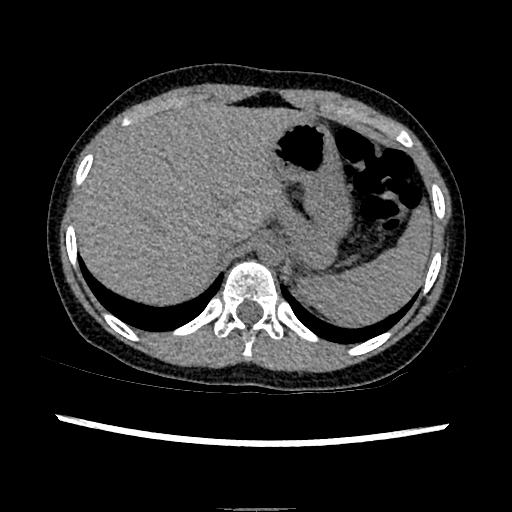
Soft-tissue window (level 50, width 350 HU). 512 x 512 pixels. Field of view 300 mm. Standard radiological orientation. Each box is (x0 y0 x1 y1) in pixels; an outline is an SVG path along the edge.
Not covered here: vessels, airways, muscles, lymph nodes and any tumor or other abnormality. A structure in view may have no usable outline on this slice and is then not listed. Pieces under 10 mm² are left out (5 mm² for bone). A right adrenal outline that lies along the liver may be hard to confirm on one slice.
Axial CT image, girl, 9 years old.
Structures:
Spinal canal: outline M246 300H253L260 304L262 307L263 313L257 321L247 323L238 317L236 313V308L241 302Z. The right lung is at outline M83 267L106 290L136 304L151 308H170L185 304L201 296L218 278L220 283L205 306L192 319L172 329L151 331L131 325L107 309L90 288L84 277Z. The left lung is at outline M284 289L304 310L312 316L326 324L345 330H358L368 326H373L399 312L406 306L407 309L388 329L360 341L340 343L338 341L327 339L307 327L296 316L290 302L283 293Z. The liver is at outline M190 106L292 109L311 114L315 119L291 123L273 139L269 155L284 186V192L275 200L273 214L252 233L221 253L213 272L194 294L169 304L144 303L117 293L87 266L77 240L78 203L96 157L114 136L157 114Z. Spleen at outline M424 202L429 207L431 220L427 258L417 287L399 307L369 323L347 324L324 315L300 290L296 278L324 276L355 268L392 248L406 229L412 212Z. Stomach at outline M304 121L319 123L331 134L352 207V220L337 246L336 257L324 269L308 266L301 255L312 226L304 209V188L285 177L272 158V146L279 133Z. The pancreas is at outline M280 198H284L287 200L307 220L310 225L299 250L296 252L294 251L278 216L276 202Z; (337 254 358 266). Large intestine: outline M342 126L361 132L378 147L400 148L415 162V170L409 179L421 187L422 198L406 212L400 224L392 231L385 230L378 222H367L359 215L361 198L344 173V161L335 141L336 130Z. Left adrenal gland: (290 282 308 304). The bones are at outline M70 226L73 228L76 240V254L74 263H72L70 260L66 248V232Z; (76 155 92 183); outline M106 315L113 316L126 325L133 332L137 339L132 340L118 333L106 321Z; outline M247 262L263 266L271 275L276 293L274 313L283 331V337L278 340L264 328H253L254 324L263 317L262 306L253 298L243 299L236 307V316L244 326L232 328L225 336L218 335L214 329L222 315L221 312L191 333L184 335L174 333L196 318L212 300H219L223 312L226 303L223 292L228 277L236 266Z; (244 342 251 355); outline M283 302L289 306L295 317L316 337L315 341H310L303 338L278 317V307Z; outline M385 333L389 334L387 339L372 350L355 355L350 353V350L356 346Z; (397 131 411 146); outline M437 253L440 256V266L433 283L425 292L424 289L426 276L431 261Z; outline M434 185L439 188L444 200V213L441 217L437 215L433 204L432 187Z. The skin surface is at outline M218 63L318 72L373 88L406 109L444 157L463 205L465 248L461 273L451 303L430 340L407 365L392 375L355 389L326 393H293L259 387H219L173 381L126 365L86 340L70 320L52 277L46 242L50 197L67 154L86 128L134 84L169 70Z.